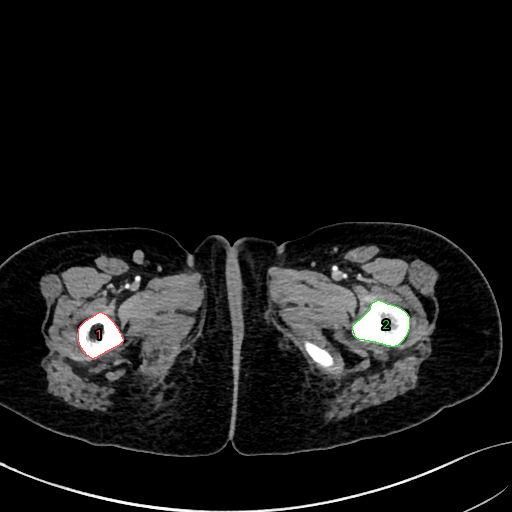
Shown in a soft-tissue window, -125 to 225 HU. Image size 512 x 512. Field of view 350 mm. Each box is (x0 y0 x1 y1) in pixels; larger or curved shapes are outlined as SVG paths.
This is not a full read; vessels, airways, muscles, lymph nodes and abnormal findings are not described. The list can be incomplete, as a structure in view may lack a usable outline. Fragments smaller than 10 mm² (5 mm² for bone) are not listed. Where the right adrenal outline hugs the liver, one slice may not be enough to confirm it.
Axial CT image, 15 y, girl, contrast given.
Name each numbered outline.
1: upper right femur
2: upper left femur
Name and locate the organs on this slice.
Upper right femur: outline M98 312L106 314L114 322L121 333L123 341L119 345L97 357L91 358L85 354L79 345L78 328L85 320Z
Upper left femur: outline M376 300L397 306L404 310L409 316L408 332L398 345H385L374 341L358 339L354 336L352 325L370 308L371 303Z
Remaining bones: outline M307 344H312L325 351L331 358V363L329 365H323L316 361L308 352L306 348Z
Body surface (skin): outline M342 222H397L420 226L453 242L477 265L495 298L502 334L499 366L481 391L396 433L331 449L285 455H248L228 447L207 455L174 457L92 445L48 431L0 406V263L24 246L60 232L100 228L158 230L187 248H193L211 236L229 240L255 237L284 242Z